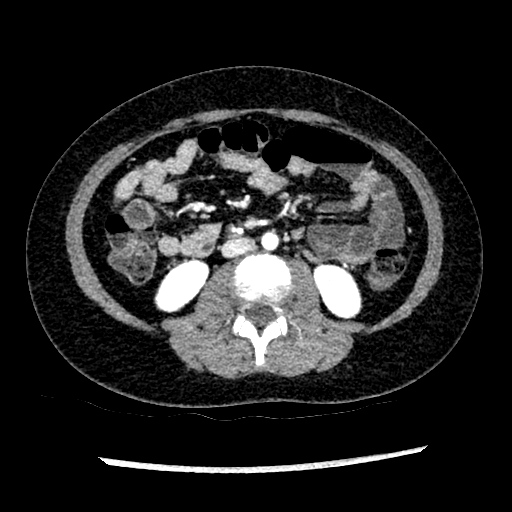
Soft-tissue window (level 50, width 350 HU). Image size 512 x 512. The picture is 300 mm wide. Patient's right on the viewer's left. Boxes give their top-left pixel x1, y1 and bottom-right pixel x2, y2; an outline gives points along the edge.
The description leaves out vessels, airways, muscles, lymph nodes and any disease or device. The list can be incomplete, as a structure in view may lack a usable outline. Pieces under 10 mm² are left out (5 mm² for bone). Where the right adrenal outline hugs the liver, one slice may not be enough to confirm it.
CT, axial slice, female aged 9, IV contrast given.
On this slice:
Small intestine: outline [246, 120, 264, 124, 274, 137, 290, 126, 303, 123, 330, 130, 368, 147, 373, 154, 373, 166, 390, 179, 403, 208, 404, 243, 398, 247, 376, 247, 369, 259, 361, 264, 336, 259, 311, 262, 302, 253, 303, 249, 312, 250, 307, 239, 295, 240, 290, 232, 314, 223, 366, 225, 371, 197, 357, 211, 316, 211, 315, 207, 324, 200, 348, 201, 354, 196, 348, 183, 334, 172, 319, 166, 309, 176, 294, 176, 285, 170, 281, 175, 290, 181, 289, 184, 268, 196, 248, 185, 249, 171, 227, 170, 200, 150, 185, 172, 166, 174, 166, 181, 177, 182, 174, 201, 156, 201, 146, 195, 138, 183, 130, 197, 119, 205, 113, 205, 112, 189, 130, 170, 153, 158, 161, 161, 172, 157, 184, 139, 203, 128]; outline [136, 198, 142, 198, 151, 204, 154, 211, 154, 220, 151, 223, 138, 227, 133, 227, 121, 212, 122, 208, 125, 205]; outline [219, 221, 222, 224, 215, 240, 213, 249, 203, 258, 184, 254, 166, 256, 161, 253, 157, 247, 158, 240, 164, 235, 180, 238, 183, 235, 189, 234, 195, 230, 201, 223, 212, 223]; about 65.4 cm² on this slice
Large intestine: outline [111, 213, 121, 214, 132, 228, 153, 226, 157, 231, 158, 237, 153, 244, 153, 249, 156, 252, 153, 272, 150, 278, 141, 284, 131, 283, 122, 272, 112, 267, 107, 261, 111, 248, 103, 229, 103, 223]; outline [383, 247, 396, 248, 399, 253, 406, 259, 406, 266, 402, 275, 393, 284, 384, 289, 376, 291, 368, 285, 367, 275, 370, 268, 373, 252]; about 13.8 cm² on this slice
Right kidney: outline [192, 259, 200, 260, 208, 267, 205, 281, 199, 290, 181, 307, 170, 312, 162, 311, 155, 303, 155, 296, 160, 284, 172, 268]; about 6.3 cm² on this slice
Left kidney: outline [321, 264, 338, 266, 348, 271, 353, 276, 361, 298, 361, 307, 354, 316, 348, 318, 338, 317, 334, 315, 324, 303, 313, 276, 314, 268]; about 6.6 cm² on this slice
Skeleton: outline [238, 316, 243, 316, 255, 328, 257, 335, 259, 337, 262, 335, 263, 331, 280, 316, 283, 316, 286, 321, 285, 333, 281, 333, 278, 336, 272, 338, 267, 343, 266, 350, 263, 354, 264, 362, 260, 365, 257, 365, 255, 362, 255, 350, 251, 340, 248, 337, 241, 336, 233, 329, 234, 323]; outline [264, 254, 275, 256, 285, 263, 289, 269, 289, 286, 287, 289, 283, 286, 278, 286, 277, 289, 279, 291, 276, 299, 263, 293, 253, 299, 247, 299, 240, 295, 243, 290, 239, 289, 235, 284, 235, 270, 246, 257]
Outer skin contour: outline [231, 66, 277, 66, 303, 70, 367, 92, 407, 118, 440, 151, 464, 185, 481, 233, 483, 264, 479, 294, 471, 317, 452, 349, 435, 367, 411, 384, 387, 395, 353, 403, 278, 401, 211, 408, 164, 407, 126, 397, 92, 381, 59, 352, 42, 327, 28, 287, 26, 235, 38, 192, 55, 163, 94, 122, 123, 102, 183, 76]